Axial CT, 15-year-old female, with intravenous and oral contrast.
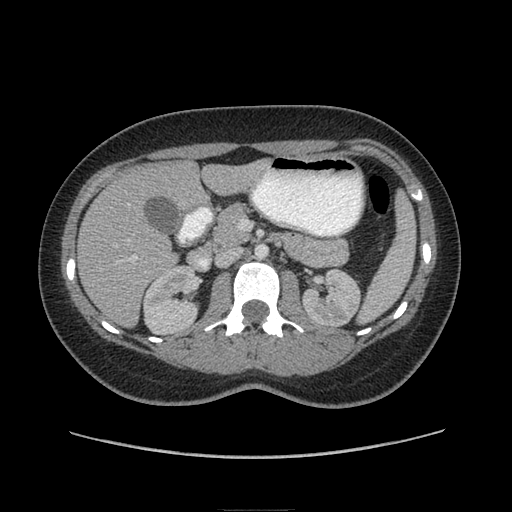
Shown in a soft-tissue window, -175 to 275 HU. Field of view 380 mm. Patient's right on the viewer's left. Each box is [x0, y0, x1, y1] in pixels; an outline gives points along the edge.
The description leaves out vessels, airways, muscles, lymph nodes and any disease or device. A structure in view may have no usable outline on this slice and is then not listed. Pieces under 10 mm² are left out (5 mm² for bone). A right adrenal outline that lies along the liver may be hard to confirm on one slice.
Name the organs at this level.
Liver, gallbladder, spleen, stomach, pancreas, duodenum, small intestine, large intestine, right kidney and left kidney.
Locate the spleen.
Outline 399,189 405,192 409,200 414,222 414,253 409,277 399,295 379,316 372,321 359,324 357,322 358,314 368,290 396,239 398,226 395,201.
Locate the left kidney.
At [302, 269, 360, 326].
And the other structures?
Liver: outline 264,157 270,159 267,167 245,191 222,195 201,181 209,199 186,208 163,193 148,196 141,207 142,217 152,229 168,238 177,260 157,274 143,290 138,322 133,328 114,322 95,305 80,278 78,238 86,212 109,184 127,171 153,162 190,160 201,168 208,164 238,166
Gallbladder: [143, 195, 181, 235]
Stomach: [174, 203, 215, 248]; outline 318,154 342,156 357,164 363,173 361,214 348,232 336,237 317,237 300,229 271,223 250,198 270,172 276,157
Pancreas: outline 236,202 241,202 245,206 247,209 247,214 238,220 235,243 227,249 218,249 213,237 214,228 223,211
Duodenum: [187, 243, 213, 271]; [282, 232, 309, 265]
Small intestine: [306, 238, 348, 267]
Large intestine: [367, 173, 392, 219]
Right kidney: outline 179,265 189,267 202,280 195,289 188,293 178,291 175,294 177,298 193,303 197,307 197,313 188,327 172,333 155,334 150,331 144,320 143,304 146,291 160,275
Bones: [66, 259, 75, 279]; [102, 321, 118, 333]; [149, 337, 161, 342]; [205, 322, 219, 330]; outline 254,262 268,265 276,273 279,285 276,302 278,313 287,322 293,322 299,326 302,331 290,323 284,322 281,325 281,337 269,334 262,327 262,324 267,320 269,307 264,301 254,298 246,301 241,307 243,316 243,328 241,331 231,335 226,334 227,325 223,321 227,318 234,304 234,281 236,275 242,265; [358, 328, 370, 334]; [393, 302, 406, 318]; [412, 190, 421, 199]; [422, 243, 431, 262]
Skin surface: outline 272,104 335,106 368,114 403,135 430,164 453,208 461,250 455,298 437,340 417,369 399,387 379,399 351,407 316,407 261,389 246,389 192,405 154,405 115,393 90,375 69,353 54,332 44,309 38,281 38,255 46,215 56,193 88,153 133,124 183,110